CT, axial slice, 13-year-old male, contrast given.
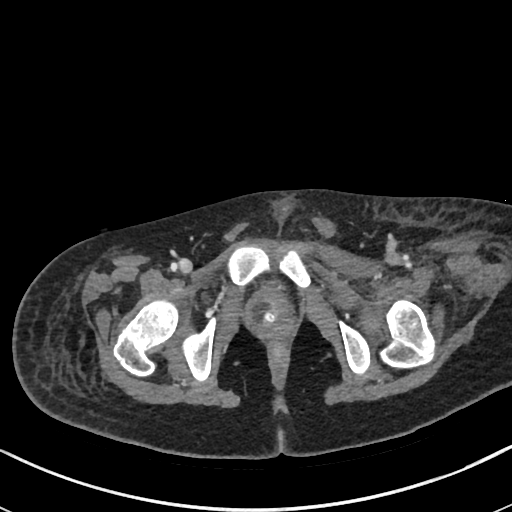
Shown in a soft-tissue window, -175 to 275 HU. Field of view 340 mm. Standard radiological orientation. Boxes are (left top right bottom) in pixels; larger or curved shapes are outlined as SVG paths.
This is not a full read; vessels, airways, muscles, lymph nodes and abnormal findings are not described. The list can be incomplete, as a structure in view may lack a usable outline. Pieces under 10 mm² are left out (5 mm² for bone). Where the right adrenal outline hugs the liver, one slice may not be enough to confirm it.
Anatomy:
- Urinary bladder: (245 287 294 341)
- Rectum: (274 348 281 361)
- Gonad (testis): (312 218 329 233)
- Right proximal femur: outline M158 300H166L174 305L177 310V323L173 333L167 339L143 351L145 357L153 363V371L148 375H137L119 362L114 354V348L122 332L142 308Z
- Left proximal femur: outline M400 300L411 302L421 310L434 341L431 358L416 366L395 367L387 363L380 355L393 341L386 315L392 305Z
- Other bones: (184 319 215 380); (229 248 268 285); outline M290 252H294L297 255L309 277V283L304 287L297 284L280 267V263Z; (340 323 369 373)
- Skin surface: outline M308 188L380 196H457L510 204L511 386L397 439L314 457L282 456L257 461L192 459L120 443L61 423L45 414L28 397L14 367V320L32 281L63 251L109 226L142 224L256 192Z